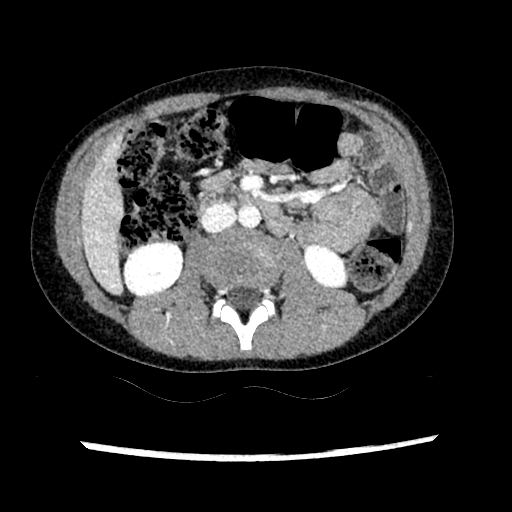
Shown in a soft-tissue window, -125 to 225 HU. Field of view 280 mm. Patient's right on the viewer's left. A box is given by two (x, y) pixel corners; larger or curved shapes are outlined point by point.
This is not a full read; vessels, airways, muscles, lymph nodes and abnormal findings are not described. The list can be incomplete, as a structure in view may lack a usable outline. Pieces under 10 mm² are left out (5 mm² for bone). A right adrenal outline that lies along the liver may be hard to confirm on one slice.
Axial CT, 9 y, boy, contrast-enhanced.
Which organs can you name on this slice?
Spinal canal, liver, duodenum, small intestine, large intestine, right kidney and left kidney.
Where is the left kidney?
Outline (310, 244) (319, 244) (325, 246) (333, 251) (341, 259) (347, 273) (347, 280) (345, 285) (335, 288) (327, 287) (320, 285) (313, 278) (304, 260) (304, 250).
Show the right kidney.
Outline (155, 242) (174, 244) (181, 252) (182, 267) (178, 277) (169, 287) (157, 293) (139, 295) (132, 292) (125, 283) (123, 274) (124, 262) (128, 255) (136, 248).
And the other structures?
- Spinal canal: outline (237, 286) (247, 286) (257, 290) (259, 293) (259, 300) (254, 307) (249, 310) (240, 310) (233, 307) (229, 303) (227, 299) (227, 293) (232, 288)
- Liver: outline (120, 133) (122, 138) (115, 159) (115, 177) (122, 201) (122, 212) (116, 245) (123, 290) (119, 296) (115, 296) (99, 284) (88, 264) (82, 238) (81, 206) (92, 165) (102, 150)
- Duodenum: outline (224, 184) (233, 184) (255, 198) (270, 200) (277, 204) (283, 211) (278, 217) (267, 219) (253, 204) (232, 206) (217, 201) (202, 208) (199, 202) (200, 198) (211, 189)
- Small intestine: outline (241, 160) (263, 161) (273, 164) (288, 164) (295, 171) (292, 173) (283, 174) (249, 172) (229, 181) (215, 185) (204, 191) (202, 191) (198, 187) (198, 184) (202, 179) (230, 168); outline (363, 127) (371, 128) (382, 139) (397, 165) (405, 193) (402, 233) (390, 233) (376, 226) (344, 255) (318, 242) (301, 248) (290, 235) (270, 233) (264, 220) (275, 220) (283, 215) (305, 218) (316, 201) (349, 185) (355, 178) (353, 173) (324, 185) (312, 184) (306, 175) (336, 162) (343, 131) (352, 132)
- Large intestine: outline (245, 94) (340, 108) (344, 120) (337, 141) (338, 154) (333, 163) (303, 172) (286, 162) (245, 159) (238, 151) (228, 124) (225, 127) (228, 148) (222, 156) (190, 162) (168, 152) (157, 165) (174, 170) (189, 183) (199, 215) (196, 234) (181, 243) (148, 241) (121, 257) (118, 233) (123, 216) (133, 208) (132, 197) (136, 189) (124, 189) (116, 170) (126, 132) (134, 124) (151, 118) (164, 118) (175, 123) (208, 106) (224, 110) (232, 100); outline (390, 237) (401, 237) (403, 241) (401, 258) (394, 276) (379, 289) (373, 291) (358, 289) (351, 283) (348, 273) (349, 262) (353, 252) (365, 240)
- Skeleton: outline (221, 299) (225, 302) (223, 304) (224, 306) (228, 305) (237, 314) (240, 322) (243, 325) (246, 325) (249, 322) (252, 313) (263, 304) (262, 302) (265, 299) (273, 304) (273, 313) (269, 315) (265, 321) (263, 321) (256, 327) (252, 335) (250, 349) (242, 349) (240, 347) (239, 338) (232, 326) (229, 323) (222, 321) (218, 316) (215, 316) (213, 314) (214, 305) (218, 300)
- Outer skin contour: outline (247, 66) (289, 67) (332, 76) (385, 96) (409, 115) (433, 147) (449, 189) (453, 246) (443, 282) (427, 308) (398, 335) (365, 353) (323, 367) (296, 371) (189, 373) (161, 369) (117, 355) (71, 327) (52, 307) (36, 279) (30, 236) (42, 183) (68, 142) (90, 121) (119, 102) (158, 84) (191, 74)